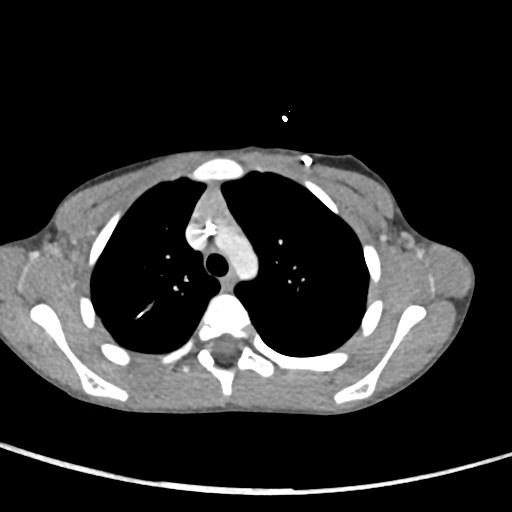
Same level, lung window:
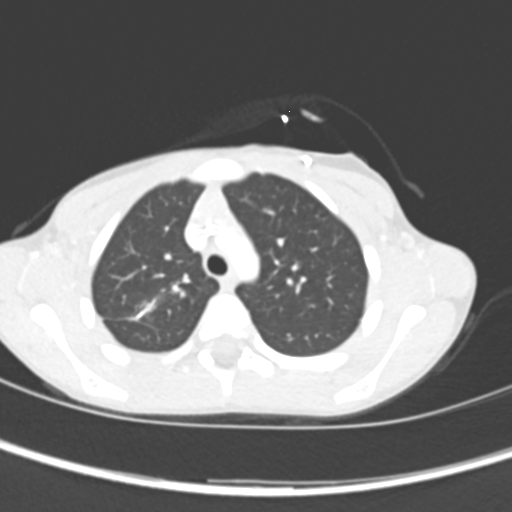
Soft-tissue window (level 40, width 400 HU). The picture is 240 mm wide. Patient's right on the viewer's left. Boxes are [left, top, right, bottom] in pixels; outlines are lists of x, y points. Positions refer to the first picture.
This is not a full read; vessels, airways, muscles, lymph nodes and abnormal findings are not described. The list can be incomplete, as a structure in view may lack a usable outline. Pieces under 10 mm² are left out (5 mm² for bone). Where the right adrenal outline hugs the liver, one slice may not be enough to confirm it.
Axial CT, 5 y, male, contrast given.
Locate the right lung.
Outline 179,180 202,186 183,229 183,238 194,252 199,253 203,271 217,282 218,289 207,300 193,330 180,345 168,351 141,351 123,345 105,325 94,306 92,277 112,235 129,210 153,188 with a hole 177,281 186,293 182,298 171,291 171,285 with a hole 154,297 156,306 150,312 137,321 129,319 145,301.
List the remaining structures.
- Thymus: [194, 183, 227, 217]
- Spinal canal: [212, 334, 240, 364]
- Esophagus: [222, 273, 236, 290]
- Left lung: outline 253,172 274,174 306,190 338,218 359,243 367,269 363,313 353,332 328,351 315,355 288,355 277,351 262,338 238,296 238,286 255,281 260,273 260,256 238,220 238,184
- Bones: outline 40,304 48,306 57,316 66,343 76,358 97,376 123,390 127,394 127,397 124,400 109,396 93,395 83,388 80,377 69,358 45,329 31,318 31,310; [80, 298, 94, 327]; outline 117,214 117,221 103,248 95,260 92,263 90,263 90,253 94,242 110,220; [102, 344, 128, 365]; outline 190,342 191,345 185,353 176,359 168,362 165,362 163,360 165,357 182,349; [194, 159, 242, 179]; outline 202,350 208,351 213,360 212,366 214,368 231,372 233,374 231,381 231,392 229,394 225,394 223,392 221,382 198,359 198,355; [199, 294, 249, 340]; outline 246,347 249,348 254,354 266,360 272,365 273,371 270,375 263,376 251,368 241,369 238,366 238,360 241,357 244,348; outline 256,335 266,346 278,354 284,356 292,358 310,358 331,353 343,353 346,355 346,359 343,363 332,370 317,371 311,369 282,367 262,353 255,346 254,339; outline 306,182 314,184 323,191 333,202 337,211 332,210 313,193 306,185; outline 411,305 422,307 425,310 425,315 408,330 391,353 377,377 373,391 365,397 338,403 334,398 338,392 364,378 382,360 394,339 402,314; [362, 300, 382, 335]; [364, 246, 380, 281]
- Skin surface: outline 238,147 275,147 355,158 386,184 405,217 418,231 456,250 467,260 473,273 473,291 463,322 448,347 419,378 374,405 334,416 134,413 93,405 64,393 1,345 2,242 22,238 39,229 69,193 100,174 166,154